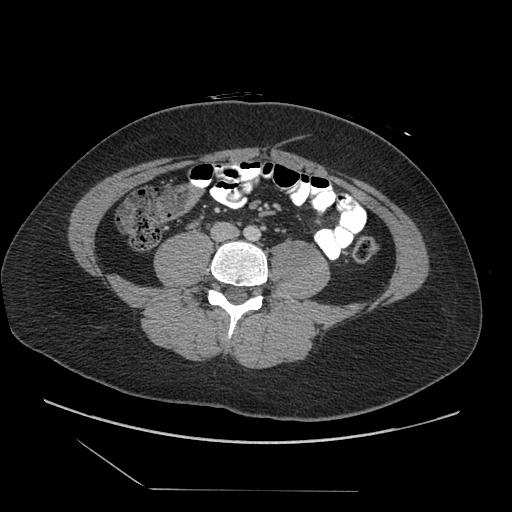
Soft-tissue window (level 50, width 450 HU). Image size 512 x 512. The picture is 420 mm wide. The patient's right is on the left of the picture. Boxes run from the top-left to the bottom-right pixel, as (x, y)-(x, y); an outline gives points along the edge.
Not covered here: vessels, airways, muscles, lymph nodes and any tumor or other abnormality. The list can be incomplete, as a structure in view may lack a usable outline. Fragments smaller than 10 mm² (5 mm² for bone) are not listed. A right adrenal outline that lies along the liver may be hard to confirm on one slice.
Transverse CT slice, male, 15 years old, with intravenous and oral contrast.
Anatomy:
[{"structure": "small bowel", "location": ["outline (256, 159) (279, 162) (324, 177) (339, 193) (353, 196) (364, 206) (369, 216) (367, 226) (334, 263) (312, 239) (318, 215) (311, 202) (308, 199) (300, 205) (294, 204) (284, 190) (268, 180) (260, 180) (247, 201) (237, 209) (226, 207) (205, 193) (185, 214) (177, 215) (175, 185) (186, 181) (186, 170) (190, 166)"]},
{"structure": "large bowel", "location": ["outline (169, 185) (173, 187) (174, 216) (164, 226) (161, 240) (148, 250) (140, 250) (130, 246) (127, 236) (118, 231) (114, 221) (114, 214) (123, 197) (137, 188)", "outline (370, 234) (375, 235) (379, 248) (369, 260) (364, 263) (358, 263) (352, 257) (352, 251) (358, 241) (364, 235)"]},
{"structure": "bone", "location": ["outline (210, 290) (220, 293) (233, 305) (240, 305) (249, 299) (259, 295) (262, 297) (261, 306) (258, 309) (248, 310) (244, 312) (235, 322) (234, 328) (231, 334) (228, 336) (230, 315) (221, 306) (217, 304) (213, 305) (209, 302) (208, 294)", "outline (230, 242) (251, 244) (263, 253) (267, 265) (267, 278) (264, 282) (256, 285) (236, 287) (232, 283) (220, 281) (213, 275) (211, 265) (216, 253) (221, 246)"]},
{"structure": "body surface (skin)", "location": ["outline (216, 96) (295, 104) (345, 118) (384, 137) (425, 174) (459, 227) (481, 296) (481, 328) (477, 342) (456, 370) (416, 395) (384, 409) (340, 421) (307, 423) (302, 420) (245, 417) (219, 407) (134, 397) (74, 373) (18, 340) (10, 325) (2, 295) (0, 267) (14, 236) (39, 201) (76, 161) (120, 128) (154, 112)"]}]